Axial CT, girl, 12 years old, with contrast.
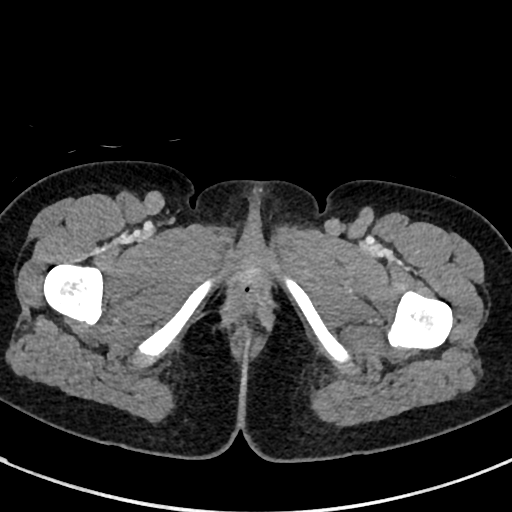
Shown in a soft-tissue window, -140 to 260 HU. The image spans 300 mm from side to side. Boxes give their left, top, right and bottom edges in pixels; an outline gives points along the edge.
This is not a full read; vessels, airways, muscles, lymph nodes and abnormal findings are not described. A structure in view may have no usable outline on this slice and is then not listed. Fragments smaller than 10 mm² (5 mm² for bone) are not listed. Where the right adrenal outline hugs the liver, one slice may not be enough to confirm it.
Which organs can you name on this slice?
Upper right femur and upper left femur.
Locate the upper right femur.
Outline (61, 264) (94, 267) (99, 270) (102, 279) (102, 293) (100, 315) (95, 322) (87, 323) (70, 317) (47, 302) (44, 294) (44, 280) (52, 268).
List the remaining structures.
- Upper left femur: outline (408, 291) (431, 300) (439, 300) (451, 309) (451, 328) (443, 342) (437, 347) (403, 347) (394, 346) (389, 342) (388, 333) (398, 304) (402, 296)
- Remaining bones: outline (207, 281) (209, 281) (210, 285) (206, 293) (172, 340) (157, 355) (143, 353) (139, 349) (139, 346) (150, 336) (161, 329) (179, 311) (190, 295) (199, 286); outline (288, 279) (295, 282) (309, 298) (326, 329) (346, 351) (347, 358) (345, 360) (339, 361) (335, 359) (324, 347) (290, 291) (286, 283) (286, 280)
- Body surface (skin): outline (102, 160) (141, 160) (164, 164) (182, 173) (198, 187) (227, 180) (280, 180) (295, 184) (317, 197) (355, 180) (382, 180) (436, 192) (474, 209) (511, 246) (510, 410) (450, 435) (397, 451) (330, 461) (277, 463) (263, 458) (243, 442) (236, 442) (221, 453) (204, 459) (172, 459) (96, 445) (46, 427) (1, 404) (1, 209) (45, 176) (71, 166)